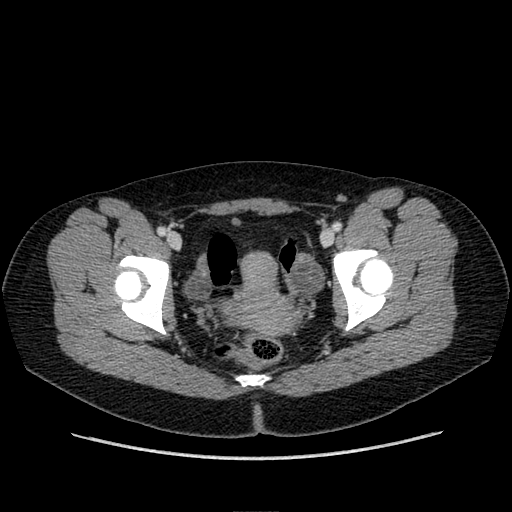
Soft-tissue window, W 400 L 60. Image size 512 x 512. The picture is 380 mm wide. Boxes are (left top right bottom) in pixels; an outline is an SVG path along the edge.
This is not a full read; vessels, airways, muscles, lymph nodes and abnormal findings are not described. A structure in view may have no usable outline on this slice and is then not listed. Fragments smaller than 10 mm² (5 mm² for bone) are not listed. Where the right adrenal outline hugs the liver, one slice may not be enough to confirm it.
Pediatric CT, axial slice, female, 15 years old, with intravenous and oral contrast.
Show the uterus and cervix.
Outline M256 251L268 254L273 260L276 271L275 283L270 289L262 292H255L249 290L245 287L242 281V261L248 254Z.
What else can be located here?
- Right femoral head: outline M126 273H132L136 275L139 281L138 292L134 297L131 298L123 297L116 288V282L118 278Z
- Large intestine: outline M218 232L227 234L233 240L237 247L240 259L239 284L228 294L221 293L212 284L207 266V244L210 238Z; outline M247 332L262 334L276 340L282 348L279 357L270 365L251 367L226 361L215 354L214 350L221 341L233 335Z; outline M289 235L294 236L298 246V253L293 260L288 273L284 275L278 269L276 262V253L282 240Z
- Left femoral head: outline M375 260L384 263L389 268L392 275L391 281L388 286L383 291L377 293L368 290L362 282V273L365 266L368 263Z
- Other bones: outline M129 255L155 258L168 265V280L161 308L164 334L128 317L121 308L124 301L133 303L141 300L150 287L142 271L137 268L121 266L119 264Z; outline M251 374L267 376L269 379H267L261 385L248 384L244 386L236 379L239 376H247Z; outline M358 249L374 250L376 254L358 264L351 279V284L359 288L365 294L370 292L377 294L382 292L385 301L381 308L373 315L347 330L345 328L348 322L347 302L335 274L333 259L341 252Z
- Skin surface: outline M246 160L293 162L365 176L400 178L437 188L462 202L489 234L510 280V293L499 332L487 359L429 395L368 423L303 437L254 435L240 439L179 435L126 421L72 397L29 370L12 332L1 282L21 239L41 216L75 198L143 178L208 164Z